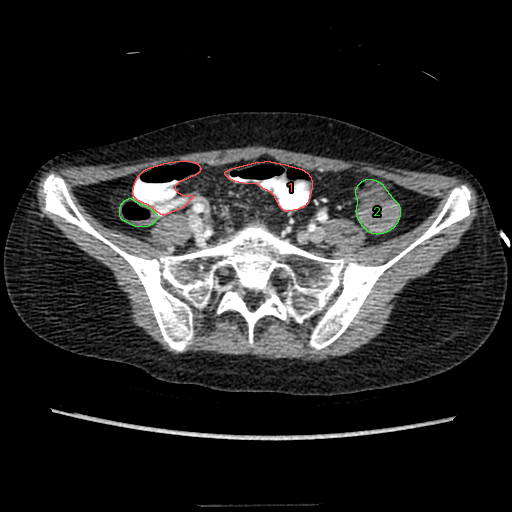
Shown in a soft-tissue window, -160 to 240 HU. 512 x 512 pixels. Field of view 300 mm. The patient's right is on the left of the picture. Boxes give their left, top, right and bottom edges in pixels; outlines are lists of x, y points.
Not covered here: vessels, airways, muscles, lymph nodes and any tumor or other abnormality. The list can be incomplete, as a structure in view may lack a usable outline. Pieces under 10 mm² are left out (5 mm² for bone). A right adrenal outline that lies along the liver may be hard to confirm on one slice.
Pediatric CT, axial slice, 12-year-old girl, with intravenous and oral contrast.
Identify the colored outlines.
1: small bowel
2: large bowel
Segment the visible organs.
- Large bowel: left=119, top=198, right=158, bottom=226; left=355, top=179, right=400, bottom=234; area 9.3 cm²
- Small bowel: left=132, top=160, right=201, bottom=215; outline (264, 161) (299, 168) (309, 174) (312, 180) (312, 189) (306, 205) (298, 209) (285, 211) (266, 189) (256, 183) (234, 181) (224, 174) (225, 171) (231, 168); area 17.0 cm²
- Bone: outline (51, 175) (63, 181) (76, 209) (94, 230) (129, 255) (156, 260) (161, 274) (165, 265) (161, 257) (211, 250) (230, 242) (240, 232) (259, 228) (312, 255) (326, 260) (342, 260) (337, 276) (339, 283) (325, 295) (327, 298) (323, 306) (301, 322) (287, 310) (285, 319) (273, 314) (259, 317) (253, 324) (250, 343) (246, 318) (233, 308) (219, 313) (218, 309) (227, 292) (237, 294) (251, 313) (273, 295) (286, 309) (291, 302) (288, 276) (281, 265) (272, 269) (264, 288) (243, 285) (230, 263) (216, 268) (212, 272) (211, 291) (202, 306) (192, 305) (182, 293) (184, 290) (161, 274) (161, 287) (187, 304) (193, 314) (192, 337) (182, 349) (175, 349) (164, 339) (145, 288) (130, 263) (107, 243) (45, 208) (47, 194) (44, 183); outline (463, 186) (470, 193) (467, 201) (469, 214) (426, 238) (386, 268) (371, 287) (358, 312) (339, 336) (320, 348) (312, 345) (310, 342) (315, 329) (344, 289) (343, 278) (347, 266) (351, 262) (363, 266) (382, 266) (392, 260) (428, 230) (442, 211) (452, 191) (456, 188) (461, 189)
- Body surface (skin): outline (228, 112) (301, 112) (334, 118) (454, 162) (469, 172) (485, 193) (510, 263) (510, 288) (499, 318) (483, 344) (452, 369) (425, 381) (321, 397) (276, 392) (232, 393) (169, 383) (125, 363) (71, 353) (45, 341) (30, 329) (17, 314) (1, 281) (1, 247) (18, 203) (40, 168) (66, 152) (111, 144) (186, 120)